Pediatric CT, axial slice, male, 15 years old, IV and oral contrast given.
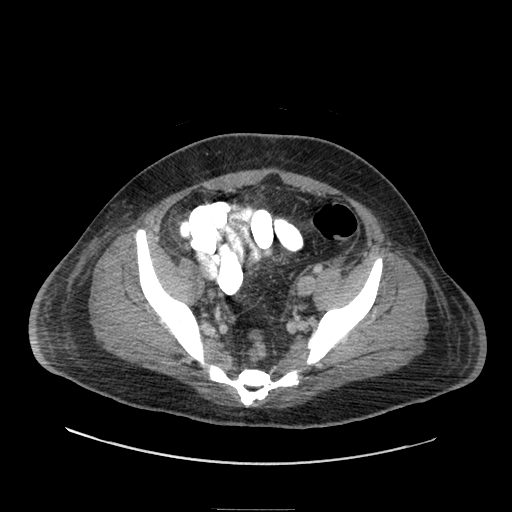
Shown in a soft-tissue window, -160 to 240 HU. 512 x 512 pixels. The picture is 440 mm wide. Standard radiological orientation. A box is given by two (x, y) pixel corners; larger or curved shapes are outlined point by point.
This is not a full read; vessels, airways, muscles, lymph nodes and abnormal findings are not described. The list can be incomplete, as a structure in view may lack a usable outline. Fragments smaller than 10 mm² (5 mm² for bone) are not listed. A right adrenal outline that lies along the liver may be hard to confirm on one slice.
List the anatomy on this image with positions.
| Organ or tissue | Where |
|---|---|
| Small intestine | outline (210, 201) (250, 206) (287, 220) (300, 233) (302, 247) (296, 251) (283, 246) (275, 247) (258, 263) (246, 267) (241, 286) (228, 295) (218, 285) (215, 262) (205, 253) (193, 250) (180, 234) (182, 220) (197, 205) |
| Rectum | outline (254, 328) (258, 329) (261, 332) (266, 352) (262, 358) (255, 362) (252, 362) (249, 358) (248, 350) (253, 345) (252, 341) (249, 338) (249, 333) |
| Large intestine | outline (330, 201) (340, 201) (347, 204) (354, 211) (357, 217) (359, 223) (357, 232) (352, 237) (344, 241) (327, 241) (322, 238) (312, 226) (311, 217) (313, 213) (322, 204) |
| Bones | outline (138, 230) (145, 232) (150, 259) (162, 288) (171, 297) (184, 303) (195, 319) (203, 350) (203, 363) (186, 351) (144, 295) (139, 279) (137, 259) (136, 234); outline (210, 366) (218, 367) (230, 380) (236, 380) (244, 370) (258, 370) (267, 374) (272, 382) (276, 382) (287, 373) (295, 371) (297, 376) (297, 383) (287, 386) (279, 385) (272, 388) (262, 399) (256, 398) (250, 404) (246, 405) (241, 400) (240, 395) (233, 386) (223, 382) (215, 381) (210, 377) with a hole (244, 384) (262, 385) (263, 387) (255, 392) (249, 392) (244, 388); outline (378, 258) (381, 259) (382, 270) (376, 296) (371, 307) (321, 358) (313, 363) (308, 363) (307, 359) (310, 353) (308, 344) (318, 328) (321, 319) (329, 310) (347, 305) (361, 291) (374, 262) |
| Skin surface | outline (236, 132) (294, 134) (327, 140) (360, 156) (387, 178) (416, 215) (441, 266) (466, 292) (481, 315) (487, 343) (485, 360) (471, 382) (426, 401) (367, 419) (329, 427) (287, 429) (218, 425) (133, 407) (52, 373) (38, 362) (28, 335) (30, 310) (36, 294) (105, 204) (129, 180) (162, 157) (198, 140) |